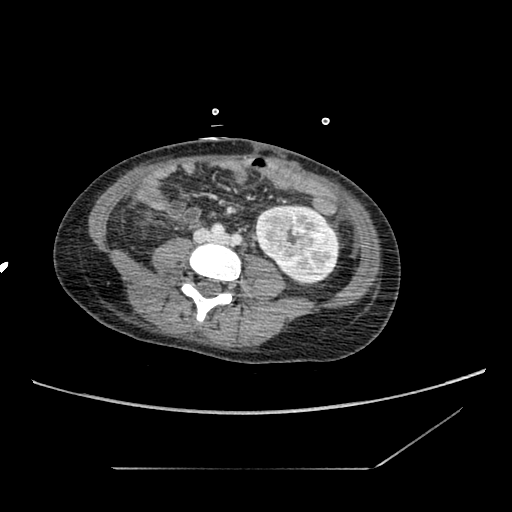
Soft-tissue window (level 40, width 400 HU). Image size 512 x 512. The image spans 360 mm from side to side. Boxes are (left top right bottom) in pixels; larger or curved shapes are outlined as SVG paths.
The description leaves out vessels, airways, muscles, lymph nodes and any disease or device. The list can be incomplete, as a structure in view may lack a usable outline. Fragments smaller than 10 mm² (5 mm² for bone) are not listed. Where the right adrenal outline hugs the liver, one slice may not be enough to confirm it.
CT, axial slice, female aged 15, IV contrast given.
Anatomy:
Liver: (133 183 145 202)
Small intestine: outline M183 161H193L196 165L195 172L192 174L187 173L178 167L169 175L162 177L159 181V196L169 202L174 200H183L188 206L199 208L201 214L198 220L194 223H183L172 219L166 213L153 209L141 200L147 192V183L154 170L167 164Z; outline M240 157L266 158L324 185L333 192L337 199L338 205L335 213L329 216L319 212L313 206L314 197L311 194L303 191L283 189L270 182L256 169H249L245 182L239 185L231 180V171L228 168L211 166L207 163L209 161Z
Left kidney: outline M282 205L302 206L315 211L323 217L337 238L335 264L327 275L317 281L303 283L288 276L258 243V217L266 210Z
Bones: outline M186 283L190 284L206 299L214 298L220 294L229 293L231 295V301L226 304L219 303L215 305L206 312L205 316L200 321L196 317L198 312L196 303L190 296L185 294L182 290L183 285Z; outline M211 243L223 246L237 256L240 262V271L239 275L235 279L222 280L208 277L198 273L191 266L190 258L192 253L198 247Z
Skin surface: outline M209 136L252 140L306 156L348 178L380 209L397 244L399 288L387 322L363 348L335 361H228L125 335L92 317L63 288L54 266V243L58 228L77 197L101 174L128 158L162 146Z